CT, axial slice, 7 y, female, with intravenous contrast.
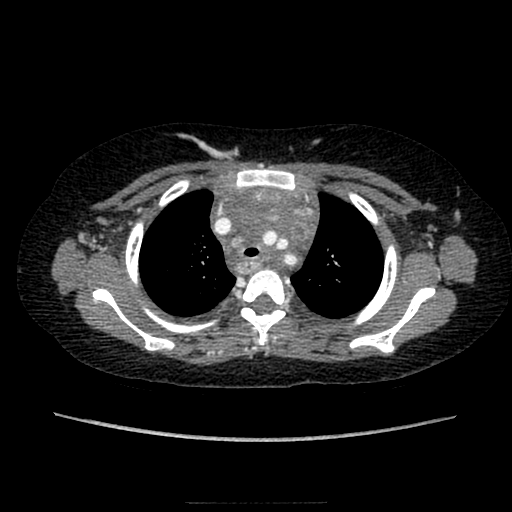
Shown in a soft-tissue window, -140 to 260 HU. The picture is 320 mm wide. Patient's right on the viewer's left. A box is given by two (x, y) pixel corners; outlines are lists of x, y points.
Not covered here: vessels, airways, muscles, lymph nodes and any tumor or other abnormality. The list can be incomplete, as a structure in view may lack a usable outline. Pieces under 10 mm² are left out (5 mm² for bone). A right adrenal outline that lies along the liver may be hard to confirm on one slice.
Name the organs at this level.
Right lung, esophagus, vertebral canal and left lung.
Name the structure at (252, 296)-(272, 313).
Vertebral canal.
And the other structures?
- Right lung: outline (199, 190) (206, 190) (213, 197) (209, 227) (221, 246) (225, 266) (235, 281) (227, 294) (207, 311) (177, 315) (161, 308) (146, 291) (140, 275) (140, 250) (148, 229) (160, 213) (174, 200)
- Esophagus: (234, 260)-(262, 275)
- Left lung: outline (322, 194) (345, 202) (365, 218) (379, 242) (383, 258) (381, 279) (372, 297) (361, 308) (343, 317) (327, 317) (313, 311) (300, 298) (291, 280) (304, 264) (314, 242) (320, 222)
- Bone: outline (97, 289) (105, 289) (108, 291) (123, 315) (138, 329) (155, 338) (162, 338) (172, 342) (174, 345) (173, 347) (170, 349) (167, 347) (160, 347) (152, 350) (147, 349) (145, 347) (144, 338) (121, 319) (116, 311) (107, 302) (102, 300) (94, 301) (92, 293); (125, 224)-(142, 281); outline (149, 312) (153, 316) (169, 324) (187, 327) (203, 326) (206, 324) (209, 325) (187, 332) (173, 331) (155, 320) (149, 315); outline (181, 181) (187, 182) (186, 189) (166, 203) (160, 204) (161, 197) (171, 187); (236, 170)-(294, 189); outline (245, 307) (250, 308) (257, 316) (264, 314) (269, 315) (275, 310) (279, 310) (285, 313) (282, 318) (268, 328) (265, 333) (266, 340) (263, 344) (258, 342) (260, 333) (257, 330) (253, 329) (254, 325) (241, 315) (241, 311); (243, 270)-(284, 304); outline (351, 194) (355, 194) (360, 197) (372, 208) (377, 217) (377, 220) (375, 222) (373, 222) (364, 215) (352, 202) (350, 199); outline (425, 287) (433, 288) (435, 292) (419, 305) (417, 311) (394, 334) (391, 340) (391, 344) (393, 346) (393, 349) (391, 351) (382, 351) (374, 345) (359, 345) (355, 347) (350, 347) (350, 343) (356, 338) (377, 334) (394, 326) (403, 317) (415, 294) (420, 289); outline (390, 248) (393, 249) (396, 256) (396, 274) (391, 291) (383, 305) (369, 319) (358, 323) (358, 319) (361, 313) (374, 298) (380, 287) (384, 274) (385, 258)
- Body surface (skin): outline (172, 122) (248, 128) (363, 124) (384, 128) (424, 144) (456, 168) (510, 232) (510, 297) (505, 307) (491, 327) (457, 355) (414, 375) (382, 383) (205, 389) (123, 379) (80, 363) (36, 323) (20, 299) (16, 264) (22, 235) (57, 178) (76, 158) (120, 134)